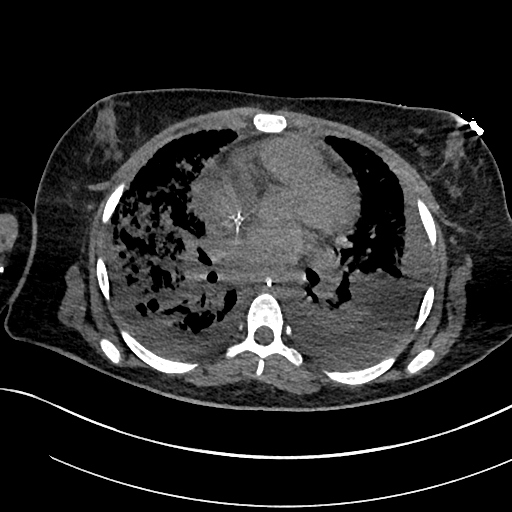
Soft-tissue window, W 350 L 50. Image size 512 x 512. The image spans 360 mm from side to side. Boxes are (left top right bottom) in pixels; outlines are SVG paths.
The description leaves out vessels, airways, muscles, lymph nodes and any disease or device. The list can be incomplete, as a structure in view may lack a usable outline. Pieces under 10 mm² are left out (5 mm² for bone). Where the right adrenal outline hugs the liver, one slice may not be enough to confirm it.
Pediatric CT, axial slice, female, 15 years old.
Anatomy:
- Right breast: outline M109 98H119L130 105L136 119L138 141L133 151L122 161L99 167L90 163L84 132L98 106Z
- Right lung: outline M123 231L128 234L133 240L139 239L142 241L149 249L146 251H141L137 246H128L120 236V234Z; outline M210 130L218 132L230 130L234 137L219 146L215 153L206 157L199 153L196 154L193 158L199 159V170L197 171L184 157L177 160L174 165L185 176L184 183L181 179L172 177L165 185H156L155 189L145 192V197L151 199L161 191L168 193L172 185L176 190L181 191L185 202V222L188 223L185 226L179 225L172 217L171 205L163 202L156 210L154 209L151 201L146 203L140 199L138 192L132 188V184L140 170L161 148L184 136Z; (151 267 169 284); (186 314 211 330); (225 291 235 309)
- Heart: outline M264 133L296 134L329 146L351 169L360 192L356 222L341 234L328 237L290 271L269 265L252 269L229 265L213 246L207 234V224L194 207V187L212 158L244 136Z
- Spinal canal: (254 326 272 345)
- Esophagus: (259 267 279 290)
- Left lung: outline M330 137L343 138L371 151L397 179L402 197L403 223L396 229L400 240L392 248L393 264L398 270L395 275L382 267L368 270L362 268L372 252L369 247L357 257L343 254L355 245L351 237L362 219L363 194L357 173L328 142Z with a hole M373 225L376 226V236L370 238L368 231Z
- Left breast: outline M455 126H460L465 132L466 146L473 160L476 178L475 182L466 193L454 199L449 195L446 188L434 180L430 174L435 168L442 164L445 156L447 134L449 130Z
- Bones: (96 260 108 297); outline M103 340H106L112 344L117 350L118 360L116 362L113 361L102 348L101 343Z; outline M121 185L123 187L118 202L115 205L109 217L104 221L103 215L105 205L111 195Z; outline M123 332L134 339L148 351L161 358L173 362H179L194 366L191 369L182 372H165L156 369L146 363L130 348L123 337Z; outline M264 294L271 296L279 308L282 322L279 335L280 339L285 347L294 350L299 354L301 361L297 364L277 352L261 357L249 349H244L234 355H228L231 348L241 344L247 338L248 314L250 308L254 300Z with a hole M262 324L268 325L274 333V340L267 346H260L253 340L254 331Z; (239 323 243 328); (254 114 285 131); (256 360 263 374); (286 326 291 334); outline M389 359H392L393 361L385 371L376 377L362 383H345L333 379L328 375L329 373L333 372L345 373L364 370Z; outline M425 350H430L433 352L432 358L415 371H410L408 368L410 363L421 352Z; outline M430 288L433 290V299L431 307L425 319L417 328L416 324L420 316V308L424 296Z; outline M419 201L426 207L433 220L435 228V241L433 243L430 240L420 216L418 207Z
- Skin surface: outline M158 88H210L294 98H361L435 108L468 120L470 128L483 138L497 165L510 207V340L464 371L398 399L327 411H245L171 399L13 337L1 322L6 307L0 315L1 197L24 203L32 201L54 147L95 102L120 92Z